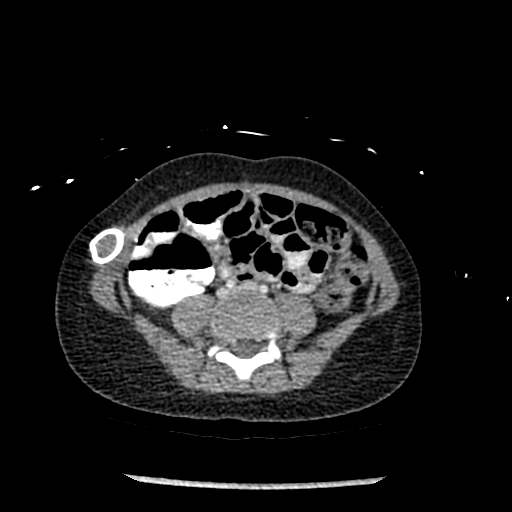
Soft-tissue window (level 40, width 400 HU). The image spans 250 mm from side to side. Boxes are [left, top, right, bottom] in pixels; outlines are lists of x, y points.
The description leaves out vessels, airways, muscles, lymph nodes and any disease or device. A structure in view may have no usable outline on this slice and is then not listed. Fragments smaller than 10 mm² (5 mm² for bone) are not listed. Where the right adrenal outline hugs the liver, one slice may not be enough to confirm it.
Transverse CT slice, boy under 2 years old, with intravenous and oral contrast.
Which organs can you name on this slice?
Small intestine and large intestine.
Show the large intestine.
Outline 354,243 363,244 367,251 369,278 363,286 352,294 351,304 344,312 336,315 323,314 314,306 311,295 321,286 325,276 334,272 338,258.
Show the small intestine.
Outline 231,187 268,190 330,210 348,220 352,240 340,253 330,254 329,269 319,285 307,294 283,291 258,280 238,282 230,278 164,309 152,308 137,298 128,286 126,265 132,242 144,222 161,210.
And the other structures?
- Skeleton: outline 272,340 279,351 279,357 275,358 271,362 259,365 251,372 249,377 246,379 241,379 238,377 235,370 231,366 225,362 217,360 213,355 208,354 210,349 216,346 221,352 227,351 237,358 249,359 260,352 266,352
- Outer skin contour: outline 201,152 250,158 295,156 313,160 357,187 392,226 417,269 422,329 415,363 406,379 390,395 365,409 315,421 256,423 201,420 125,407 99,395 75,374 62,351 55,319 57,277 68,246 95,215 145,173 173,158